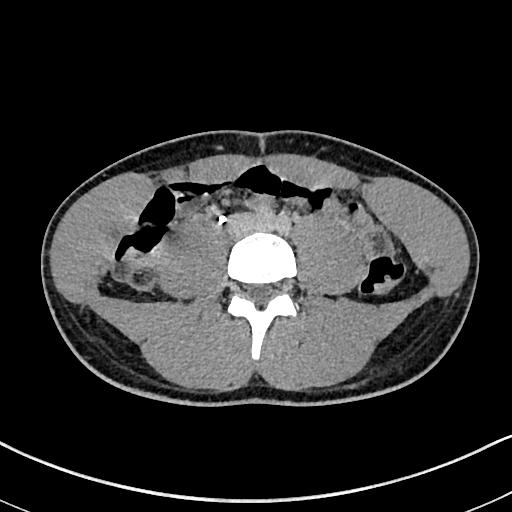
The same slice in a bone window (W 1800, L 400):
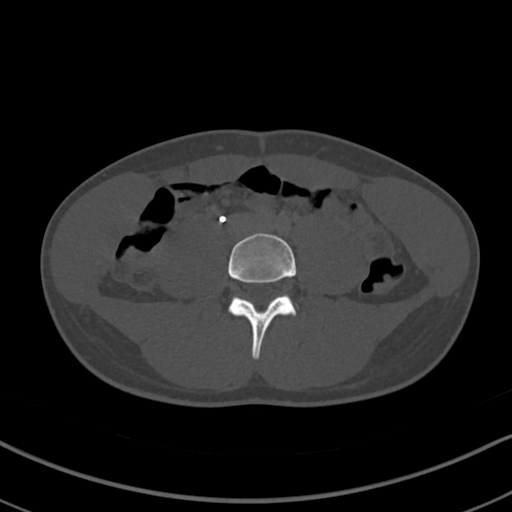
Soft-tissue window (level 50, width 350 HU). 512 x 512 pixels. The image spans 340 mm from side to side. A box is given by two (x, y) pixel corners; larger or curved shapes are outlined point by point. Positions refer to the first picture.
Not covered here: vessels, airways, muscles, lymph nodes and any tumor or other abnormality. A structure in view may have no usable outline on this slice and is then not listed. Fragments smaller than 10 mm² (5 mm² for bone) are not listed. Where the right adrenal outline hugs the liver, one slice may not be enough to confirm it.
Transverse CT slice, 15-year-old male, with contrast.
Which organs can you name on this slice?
Large intestine and small intestine.
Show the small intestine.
Outline (260, 163) (294, 182) (311, 187) (331, 186) (340, 200) (357, 200) (377, 224) (387, 229) (394, 252) (384, 251) (367, 258) (359, 234) (345, 219) (326, 214) (303, 214) (282, 199) (273, 202) (268, 213) (254, 211) (244, 206) (243, 192) (233, 186) (218, 192) (191, 215) (180, 220) (177, 218) (177, 197) (168, 183) (178, 180) (210, 183) (233, 180) (247, 168); about 27.7 cm² on this slice.
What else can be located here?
- Large intestine: outline (160, 185) (173, 193) (176, 213) (167, 236) (155, 250) (155, 285) (149, 291) (140, 291) (126, 282) (115, 280) (110, 273) (110, 266) (120, 237) (134, 229) (138, 214); (358, 254)-(406, 295); about 23.5 cm² on this slice
- Skeleton: outline (258, 232) (275, 235) (288, 244) (295, 259) (295, 275) (283, 277) (274, 282) (248, 283) (235, 279) (228, 274) (227, 266) (232, 248) (240, 240); outline (284, 294) (290, 298) (296, 314) (294, 316) (291, 314) (278, 314) (271, 320) (262, 340) (259, 357) (254, 359) (251, 354) (251, 324) (246, 317) (242, 315) (235, 316) (228, 311) (231, 300) (236, 295) (250, 301) (258, 311) (262, 312) (275, 297)
- Outer skin contour: outline (214, 130) (305, 130) (347, 140) (421, 174) (463, 209) (477, 238) (477, 282) (457, 337) (428, 372) (389, 393) (346, 403) (311, 407) (268, 403) (198, 407) (130, 393) (107, 383) (80, 362) (60, 335) (42, 286) (40, 256) (52, 216) (77, 187) (117, 160) (167, 140)